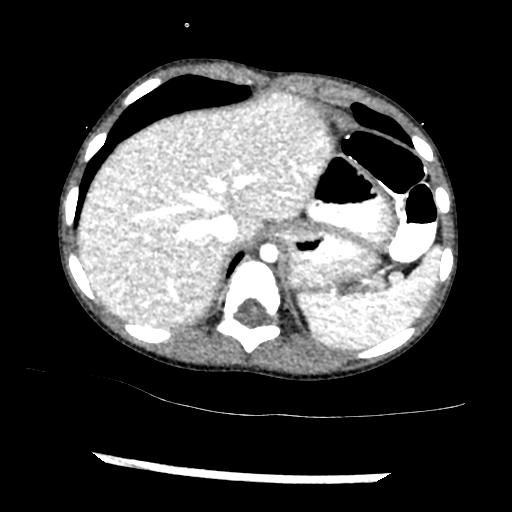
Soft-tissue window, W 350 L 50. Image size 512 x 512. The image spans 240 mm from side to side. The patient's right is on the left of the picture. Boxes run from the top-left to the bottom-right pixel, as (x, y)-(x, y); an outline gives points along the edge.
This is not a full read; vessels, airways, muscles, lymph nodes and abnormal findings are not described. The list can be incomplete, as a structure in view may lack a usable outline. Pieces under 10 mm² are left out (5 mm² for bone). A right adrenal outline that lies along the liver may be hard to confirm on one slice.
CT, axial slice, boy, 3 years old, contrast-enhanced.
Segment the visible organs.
- Spinal canal: (234, 297)-(268, 329)
- Right lung: outline (181, 76) (198, 76) (214, 82) (226, 82) (245, 87) (247, 92) (232, 101) (186, 107) (162, 115) (132, 131) (117, 141) (102, 159) (82, 196) (81, 185) (86, 169) (106, 143) (120, 117) (135, 102)
- Left lung: outline (357, 104) (360, 104) (377, 114) (390, 118) (407, 137) (407, 141) (391, 133) (359, 121) (354, 110) (354, 106)
- Esophagus: (258, 223)-(277, 240)
- Liver: outline (267, 88) (282, 90) (317, 104) (325, 110) (331, 123) (334, 146) (315, 178) (305, 208) (297, 215) (265, 222) (251, 242) (230, 249) (221, 267) (211, 309) (198, 322) (181, 329) (166, 329) (131, 323) (113, 314) (94, 293) (80, 262) (77, 245) (84, 204) (101, 166) (125, 140) (155, 122) (179, 114) (239, 104)
- Spleen: outline (437, 244) (441, 245) (442, 252) (436, 284) (427, 306) (410, 325) (374, 346) (354, 352) (332, 349) (314, 336) (298, 303) (298, 293) (343, 294) (386, 290) (391, 286) (389, 276) (392, 272) (400, 272) (405, 278)
- Stomach: outline (334, 156) (350, 160) (384, 190) (395, 212) (395, 230) (377, 270) (368, 278) (330, 289) (295, 291) (286, 278) (285, 250) (278, 237) (278, 223) (297, 217) (306, 210) (319, 174)
- Pancreas: (354, 274)-(387, 291)
- Large intestine: outline (326, 105) (360, 126) (409, 147) (423, 161) (437, 207) (438, 226) (423, 258) (411, 269) (383, 265) (398, 226) (394, 202) (362, 167) (345, 155) (333, 152) (335, 132)
- Skeleton: (65, 187)-(77, 224); outline (71, 255) (75, 256) (79, 261) (90, 286) (93, 298) (87, 296) (76, 283) (69, 268) (69, 258); (85, 133)-(105, 160); (125, 78)-(159, 104); (125, 324)-(169, 343); outline (249, 261) (260, 262) (271, 271) (279, 296) (279, 304) (275, 312) (270, 314) (255, 297) (247, 297) (238, 305) (232, 317) (250, 329) (273, 325) (279, 329) (279, 333) (274, 338) (259, 343) (248, 352) (236, 338) (222, 333) (217, 328) (225, 319) (226, 294) (234, 277) (244, 263); outline (406, 328) (412, 328) (413, 332) (401, 345) (396, 348) (383, 354) (372, 357) (360, 357) (358, 355) (384, 342); (412, 136)-(432, 160); (435, 187)-(449, 212); (439, 248)-(452, 280)
- Outer skin contour: outline (190, 60) (225, 60) (267, 70) (308, 72) (350, 80) (391, 101) (429, 137) (451, 186) (457, 224) (457, 262) (441, 311) (411, 347) (373, 369) (325, 380) (292, 380) (240, 371) (202, 371) (169, 365) (128, 347) (102, 329) (85, 311) (68, 283) (60, 257) (60, 205) (68, 178) (89, 134) (133, 84) (158, 68)